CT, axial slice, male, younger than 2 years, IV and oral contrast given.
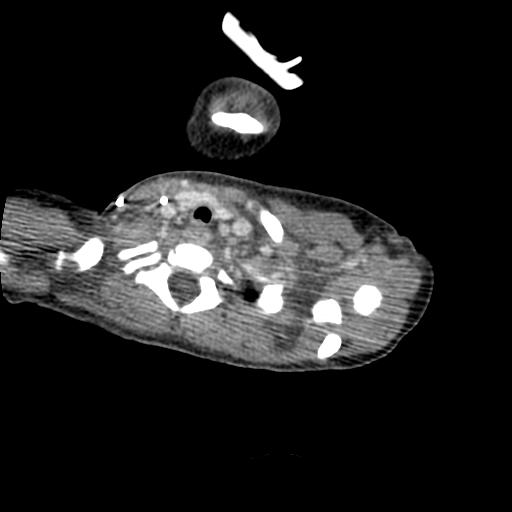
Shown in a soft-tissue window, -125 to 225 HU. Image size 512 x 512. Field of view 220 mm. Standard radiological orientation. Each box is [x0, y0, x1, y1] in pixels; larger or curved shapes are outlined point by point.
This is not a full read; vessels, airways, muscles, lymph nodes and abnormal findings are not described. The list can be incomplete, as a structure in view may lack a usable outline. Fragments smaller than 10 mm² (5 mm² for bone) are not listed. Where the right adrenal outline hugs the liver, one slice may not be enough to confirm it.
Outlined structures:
Spinal canal at [168, 272, 200, 305]. Left lung: [246, 290, 255, 299]. Esophagus at [182, 228, 212, 242]. Bones at [72, 238, 102, 269]; [119, 241, 157, 259]; [124, 253, 160, 273]; outline 163,263 165,263 171,270 166,281 170,296 178,308 176,310 173,310 167,306 160,297 147,285 136,281 136,277 141,271 145,272 155,269; [168, 243, 211, 272]; outline 204,276 213,280 218,296 221,300 214,307 209,309 191,313 182,311 181,309 184,306 191,303 201,293 200,278; [212, 112, 262, 133]; [258, 284, 282, 313]; [260, 211, 283, 242]; [313, 299, 341, 323]; [318, 333, 341, 358]; [353, 285, 381, 315]. Skin surface: outline 186,170 219,172 260,184 336,198 381,219 407,238 433,268 433,288 418,321 389,352 368,363 341,369 278,371 267,367 233,365 143,343 31,301 12,302 7,298 0,272 0,239 3,210 10,190 35,188 54,197 76,197 100,204 97,208 103,213 110,202 135,184 159,174; outline 230,77 247,80 266,90 277,105 279,125 269,142 257,153 224,161 212,157 191,142 188,123 205,89 218,80.